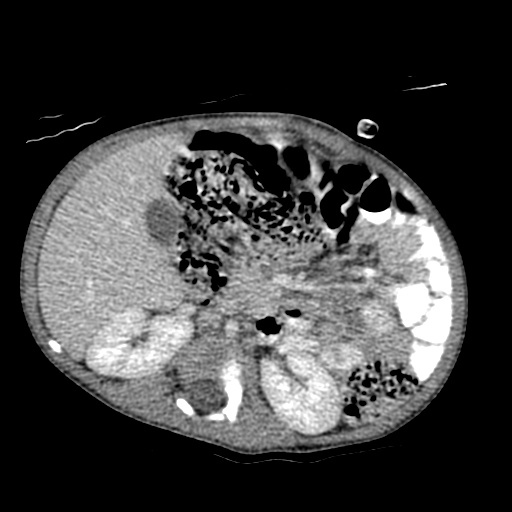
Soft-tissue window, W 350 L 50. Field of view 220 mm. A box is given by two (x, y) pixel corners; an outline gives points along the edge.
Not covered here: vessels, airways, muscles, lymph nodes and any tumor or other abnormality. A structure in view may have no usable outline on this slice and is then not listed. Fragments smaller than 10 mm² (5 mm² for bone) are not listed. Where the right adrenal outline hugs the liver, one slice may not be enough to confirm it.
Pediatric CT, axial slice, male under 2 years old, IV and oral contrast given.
On this slice:
Liver: outline (175, 132) (187, 132) (187, 140) (163, 172) (163, 191) (157, 191) (148, 198) (143, 222) (148, 237) (164, 251) (177, 274) (179, 301) (165, 309) (135, 304) (114, 313) (98, 325) (83, 359) (77, 360) (50, 331) (41, 308) (37, 274) (48, 226) (66, 196) (97, 164) (122, 150)
Right kidney: outline (133, 308) (144, 309) (151, 316) (184, 316) (192, 322) (193, 334) (167, 364) (153, 375) (114, 377) (97, 373) (87, 362) (87, 352) (95, 334) (108, 320)
Gallbladder: outline (157, 195) (163, 197) (174, 209) (177, 215) (177, 231) (175, 242) (168, 251) (151, 237) (146, 224) (146, 209) (148, 203) (153, 196)
Large intestine: outline (232, 128) (265, 130) (265, 139) (277, 149) (289, 173) (306, 184) (313, 185) (322, 176) (321, 158) (333, 164) (333, 185) (321, 196) (318, 206) (319, 214) (329, 228) (329, 243) (318, 260) (299, 270) (273, 273) (269, 277) (251, 267) (235, 268) (225, 279) (225, 289) (217, 294) (218, 302) (213, 306) (200, 306) (183, 299) (179, 274) (166, 255) (172, 251) (178, 238) (179, 215) (164, 196) (162, 181) (167, 168) (196, 131); outline (378, 358) (396, 360) (405, 364) (420, 380) (419, 390) (391, 415) (368, 425) (350, 427) (342, 416) (339, 382) (365, 362)
Spinal canal: outline (204, 381) (214, 382) (224, 391) (226, 395) (226, 401) (221, 409) (214, 412) (208, 412) (198, 409) (190, 403) (188, 396) (190, 387) (193, 384)
Duodenum: outline (222, 291) (230, 296) (262, 296) (265, 294) (278, 291) (280, 294) (280, 304) (276, 310) (269, 313) (242, 313) (228, 307) (220, 300) (218, 295)
Pancreas: outline (236, 269) (252, 269) (260, 272) (271, 281) (275, 289) (259, 294) (228, 293) (226, 291) (226, 281) (229, 275)
Small intestine: outline (338, 161) (371, 168) (402, 184) (426, 213) (440, 241) (451, 276) (453, 309) (441, 355) (424, 382) (406, 362) (380, 355) (368, 357) (335, 379) (310, 352) (292, 349) (281, 356) (274, 348) (260, 345) (254, 337) (254, 317) (273, 314) (280, 309) (281, 286) (288, 276) (309, 269) (328, 251) (331, 229) (320, 204) (335, 185)
Left kidney: outline (289, 351) (302, 351) (311, 355) (337, 386) (341, 400) (339, 419) (332, 428) (323, 433) (307, 434) (289, 427) (263, 391) (261, 362) (264, 357) (290, 379) (292, 394) (301, 394) (308, 389) (308, 377) (297, 374) (288, 367) (286, 355)
Stomach: outline (269, 129) (293, 136) (317, 160) (321, 168) (321, 172) (315, 182) (309, 183) (303, 181) (290, 172) (278, 148) (266, 137) (267, 131)
Skeleton: (49, 341)-(60, 351); (177, 398)-(192, 414); outline (234, 363) (236, 364) (235, 367) (239, 371) (236, 378) (241, 387) (241, 398) (237, 406) (235, 418) (231, 421) (224, 414) (222, 419) (211, 419) (211, 415) (220, 414) (228, 404) (229, 398) (225, 390) (226, 381) (222, 376) (224, 375) (224, 370) (226, 371) (228, 367)
Outer skin contour: outline (272, 112) (323, 122) (378, 152) (402, 170) (443, 219) (463, 265) (467, 292) (465, 330) (447, 378) (416, 415) (391, 432) (368, 441) (307, 452) (245, 453) (141, 421) (102, 402) (62, 372) (37, 343) (22, 306) (20, 270) (30, 221) (51, 182) (78, 153) (115, 132) (155, 120) (196, 114)